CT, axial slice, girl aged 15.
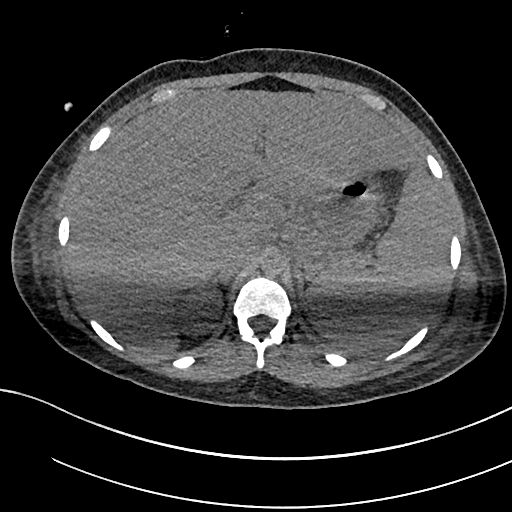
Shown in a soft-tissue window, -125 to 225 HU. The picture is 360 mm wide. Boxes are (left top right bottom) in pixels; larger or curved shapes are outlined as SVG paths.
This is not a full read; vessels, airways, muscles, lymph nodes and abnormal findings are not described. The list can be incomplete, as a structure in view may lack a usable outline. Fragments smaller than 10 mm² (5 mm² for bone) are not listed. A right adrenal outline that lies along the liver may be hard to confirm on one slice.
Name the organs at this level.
Liver, right kidney, vertebral canal, pancreas, left adrenal, spleen and stomach.
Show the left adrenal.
At (296 284 304 307).
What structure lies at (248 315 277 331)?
Vertebral canal.
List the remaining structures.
- Liver: outline M226 91L315 92L350 98L394 128L423 163L356 173L320 189L307 202L289 211L279 243L266 245L253 253L228 281L195 284L181 295L173 311V324L180 340V346L174 353L161 358L135 356L100 323L87 317L71 294L64 268L70 237L67 216L70 196L90 157L135 117L179 96Z
- Right kidney: (176 286 222 339)
- Pancreas: outline M293 211L304 213L320 235L335 249L347 250L365 246L371 249V256L357 265L324 267L313 278L307 279L294 255L288 237V221Z
- Spleen: outline M414 168H422L431 175L449 206L451 280L447 297L436 318L392 352L376 358L348 355L332 346L315 328L307 291L323 269L355 267L373 258L378 241L396 215L404 179Z
- Stomach: outline M355 176L367 178L374 186L375 224L358 245L349 248L335 247L314 225L308 205L324 189Z
- Bone: (58 218 69 244); outline M103 128H107L109 130L108 136L98 148L94 150L90 149V144L94 136Z; outline M93 321L101 326L121 347V349L105 341L92 326Z; (154 89 173 103); (174 356 193 368); outline M257 278H264L275 282L284 291L290 307L289 313L285 318L284 332L281 340L279 343L274 342L264 348L263 365L261 367L257 365L258 353L256 347L242 338L238 318L234 313V306L241 289L249 281Z with a hole M257 313H265L278 319L277 325L270 332L271 337L269 339L266 338L262 342L251 336L253 332L246 321L250 315Z; (326 354 345 366); outline M366 94L373 96L381 101L384 104V107L381 109H376L366 103L362 99V96Z; outline M423 329H425L426 331L421 340L416 345L399 355L389 359L387 358L390 355L399 351L410 339Z; (427 156 442 177); (450 237 460 268)
- Body surface (skin): outline M248 48L318 52L352 60L384 74L425 109L457 153L495 235L507 281V297L499 326L487 346L454 373L416 391L344 407L273 409L199 403L145 389L89 365L61 347L22 300L14 282L10 258L14 227L32 183L66 137L112 93L157 64L182 58H209Z